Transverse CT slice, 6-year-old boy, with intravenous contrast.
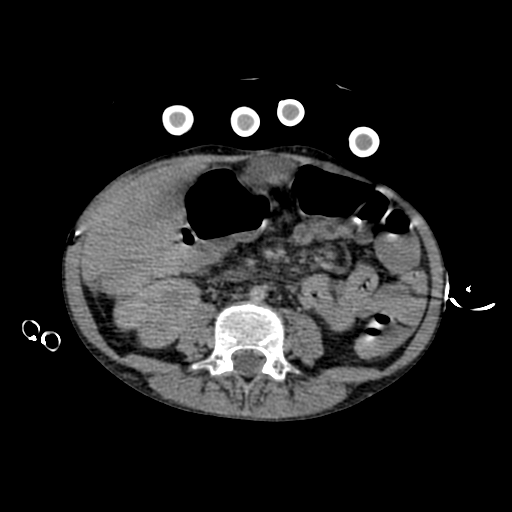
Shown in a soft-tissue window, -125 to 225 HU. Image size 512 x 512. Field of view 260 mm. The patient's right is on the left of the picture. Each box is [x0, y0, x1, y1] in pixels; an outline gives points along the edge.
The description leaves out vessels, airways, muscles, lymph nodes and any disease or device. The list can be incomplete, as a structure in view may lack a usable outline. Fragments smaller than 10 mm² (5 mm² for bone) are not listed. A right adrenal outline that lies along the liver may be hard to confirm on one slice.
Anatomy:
| Label | Position |
|---|---|
| Liver | outline 182,163 196,163 202,167 154,236 97,278 85,281 81,274 83,243 90,225 106,201 137,176 |
| Gallbladder | [240, 155, 294, 182] |
| Small bowel | outline 351,218 360,220 375,234 384,231 405,235 414,229 417,231 422,250 417,268 425,273 427,282 427,305 417,325 402,323 390,310 382,308 369,316 357,318 341,333 331,335 327,318 305,295 304,282 313,274 323,274 323,286 340,300 345,295 347,280 356,260 374,265 380,288 398,279 378,259 371,242 363,245 340,238 323,239 319,235 307,245 301,245 292,238 291,230 297,223 |
| Large bowel | outline 217,165 231,167 240,182 274,199 269,228 251,242 238,242 220,261 201,272 161,277 126,296 93,293 87,284 141,251 163,228 196,177; outline 304,162 377,186 397,207 408,214 411,227 405,233 395,234 372,227 357,216 330,219 302,215 292,202 290,180; outline 381,310 387,311 401,324 411,326 414,330 405,341 390,352 379,358 366,360 355,353 353,347 354,342 370,318 |
| Right kidney | outline 174,278 184,279 194,284 200,291 199,300 173,341 160,347 147,347 140,341 135,327 126,329 117,325 114,318 116,303 149,284 |
| Bone | outline 240,302 264,305 275,313 282,329 283,357 296,366 300,374 285,373 282,378 275,378 264,373 262,368 266,356 259,349 246,347 232,352 230,356 232,368 229,371 213,374 206,367 192,368 193,364 206,359 214,352 216,323 220,314 226,307 |
| Body surface (skin) | outline 223,143 239,146 253,159 276,145 297,144 313,148 345,163 357,175 373,179 380,186 396,192 427,223 443,257 449,285 448,301 427,350 393,383 350,407 310,419 255,421 218,417 181,410 140,393 106,369 80,340 64,302 61,267 66,242 81,209 105,184 142,162 190,144 |